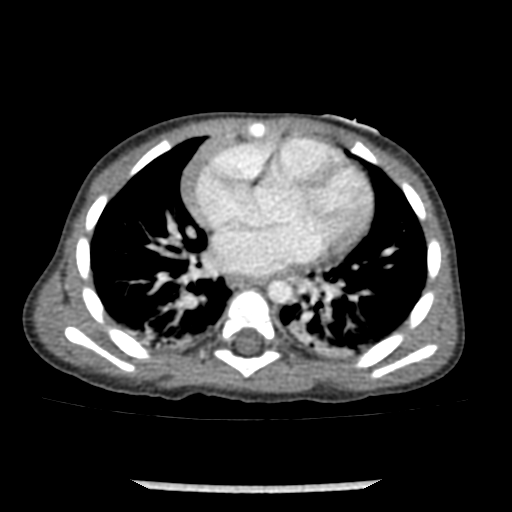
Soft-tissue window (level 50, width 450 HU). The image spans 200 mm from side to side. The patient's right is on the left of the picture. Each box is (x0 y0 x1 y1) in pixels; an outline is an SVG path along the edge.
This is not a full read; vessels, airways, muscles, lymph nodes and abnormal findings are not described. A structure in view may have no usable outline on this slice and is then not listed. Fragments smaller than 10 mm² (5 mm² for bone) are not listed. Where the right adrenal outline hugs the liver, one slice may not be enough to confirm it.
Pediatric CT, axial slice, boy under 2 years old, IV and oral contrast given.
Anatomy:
[{"structure": "right lung", "location": ["outline M192 137H201L203 142L183 173L181 192L188 210L206 234L207 246L190 259L188 274L194 280L220 276L229 286L231 295L220 318L196 335L177 337L150 327H123L109 316L92 281L90 241L94 228L108 201L132 176L156 157Z"]},
{"structure": "thymus", "location": ["outline M215 138H230L234 140L235 143L233 145L222 148L213 155L200 169L197 175L194 189V198L201 214L207 223V227L204 228L193 215L184 200L182 194V177L187 164L201 146Z"]},
{"structure": "heart", "location": ["outline M285 136L319 140L352 161L369 186L372 198L369 220L353 245L314 265L270 274L233 268L219 258L212 244L209 223L198 203L200 176L216 156L229 148L245 142Z"]},
{"structure": "esophagus", "location": ["(226 275 262 284)"]},
{"structure": "spinal canal", "location": ["(235 330 261 354)"]},
{"structure": "left lung", "location": ["outline M374 171L384 174L401 191L413 211L425 242L426 266L423 287L411 309L396 325L379 332L346 309L350 305L356 306L368 293L353 289L344 276L346 270L359 267L348 257L368 234L375 215Z"]},
{"structure": "bones", "location": ["outline M68 327L76 328L109 354L123 362L132 365L134 367L133 370L126 371L94 350L81 344L70 341L65 334V329Z", "(76 238 89 278)", "(82 288 102 322)", "(86 196 106 230)", "(109 329 148 358)", "outline M164 140L169 144L170 147L154 157L134 173H131L132 168L139 160L152 148Z", "outline M218 350H227L232 355L245 359L258 358L267 351L276 352L279 355L274 360L258 368L249 375L245 376L239 370L219 358L215 354V352Z", "outline M251 290L259 294L267 305L269 321L273 330V337L268 339L254 327L244 326L234 332L228 338H225L223 336V330L226 322L230 318L228 311L233 300L243 292Z", "(249 123 265 136)", "(352 142 376 162)", "(357 334 402 367)", "outline M427 345L436 346L433 353L429 356L418 361H413L405 364L379 377L372 376L375 370L392 364Z", "(402 183 425 218)", "(410 292 433 327)", "(428 240 440 277)"]},
{"structure": "skin surface", "location": ["outline M225 111L310 113L348 118L380 132L421 166L437 191L449 221L463 307V345L457 360L444 375L411 391L347 403L259 404L208 397L159 399L121 394L91 385L57 369L37 353L24 328L26 300L54 252L74 199L92 168L119 143L150 126L193 114Z"]}]